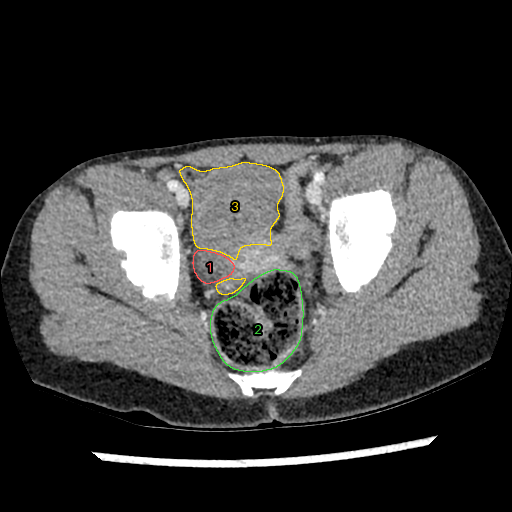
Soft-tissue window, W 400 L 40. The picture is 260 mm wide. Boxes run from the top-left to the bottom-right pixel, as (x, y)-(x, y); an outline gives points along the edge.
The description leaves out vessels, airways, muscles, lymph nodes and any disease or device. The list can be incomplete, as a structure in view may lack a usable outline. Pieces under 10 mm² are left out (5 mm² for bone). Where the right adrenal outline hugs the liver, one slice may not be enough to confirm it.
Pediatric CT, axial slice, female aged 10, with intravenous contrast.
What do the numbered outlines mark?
1: urinary bladder
2: rectum
3: small intestine
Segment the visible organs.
Small intestine: outline (241, 162) (275, 169) (281, 178) (283, 192) (277, 204) (279, 216) (270, 229) (271, 244) (245, 245) (233, 259) (219, 251) (195, 245) (191, 227) (192, 199) (179, 170) (190, 166) (205, 171); (215, 278)-(245, 294)
Urinary bladder: outline (197, 250) (206, 250) (225, 256) (233, 263) (233, 271) (228, 276) (214, 282) (205, 283) (201, 281) (194, 272) (192, 263) (193, 255)
Rectum: outline (273, 269) (290, 271) (299, 282) (303, 310) (300, 340) (292, 353) (276, 367) (262, 371) (234, 369) (222, 360) (212, 341) (212, 311) (218, 303) (235, 295) (254, 278)
Uterus and cervix: outline (249, 246) (266, 247) (277, 250) (286, 255) (291, 260) (292, 267) (290, 269) (273, 267) (251, 275) (237, 277) (234, 275) (234, 272) (240, 252) (244, 248)
Large intestine: outline (303, 160) (318, 162) (299, 180) (299, 186) (304, 213) (321, 231) (319, 247) (312, 252) (316, 265) (309, 299) (303, 293) (302, 283) (294, 269) (292, 256) (277, 246) (271, 237) (272, 234) (280, 232) (284, 224) (284, 174) (291, 165)
Skeleton: outline (120, 210) (162, 212) (173, 221) (179, 245) (179, 276) (173, 297) (170, 298) (164, 293) (146, 297) (142, 287) (135, 285) (126, 275) (122, 266) (126, 253) (114, 246) (110, 232) (112, 217); outline (298, 370) (301, 372) (300, 374) (281, 393) (276, 393) (274, 387) (253, 387) (251, 390) (251, 394) (247, 395) (242, 391) (239, 384) (230, 376) (231, 374) (239, 376) (248, 376) (258, 373) (264, 374) (270, 371) (278, 373) (288, 373) (295, 372); outline (376, 190) (389, 194) (395, 211) (395, 225) (389, 234) (391, 247) (377, 273) (356, 291) (347, 291) (336, 275) (332, 259) (329, 237) (332, 202) (342, 197)
Outer skin contour: outline (360, 134) (410, 140) (453, 161) (474, 183) (510, 242) (510, 299) (493, 348) (478, 367) (441, 389) (377, 413) (317, 425) (269, 424) (241, 431) (179, 429) (144, 414) (113, 411) (68, 397) (44, 387) (33, 378) (22, 358) (1, 299) (1, 257) (30, 203) (67, 171) (107, 154) (203, 140)